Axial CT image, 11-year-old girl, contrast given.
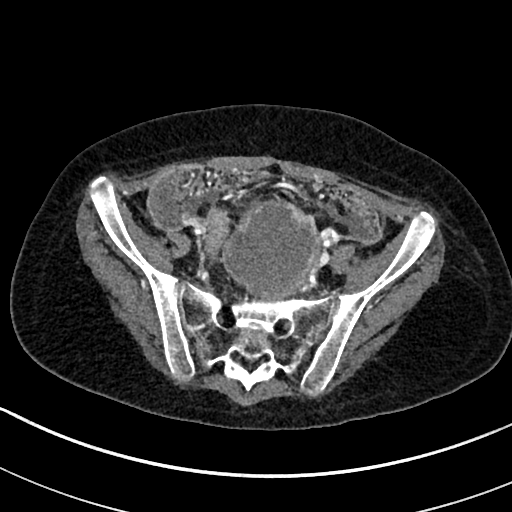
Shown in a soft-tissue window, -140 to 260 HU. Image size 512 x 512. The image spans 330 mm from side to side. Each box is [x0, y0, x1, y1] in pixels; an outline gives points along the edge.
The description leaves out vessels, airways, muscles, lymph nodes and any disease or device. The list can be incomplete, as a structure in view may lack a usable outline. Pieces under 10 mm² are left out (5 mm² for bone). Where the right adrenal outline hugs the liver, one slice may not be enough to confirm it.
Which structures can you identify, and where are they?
Large intestine: [205, 208, 229, 264]; [325, 202, 340, 217]
Uterus and cervix: outline 273,198 292,202 306,212 320,236 321,252 303,286 283,297 265,298 246,291 232,278 222,260 222,248 248,205
Bones: outline 100,177 107,177 110,181 119,214 136,249 152,267 177,280 174,284 174,291 177,294 176,305 181,330 193,363 191,377 186,378 172,372 166,358 160,319 149,280 143,270 110,237 96,209 90,187; outline 185,282 211,294 220,302 215,320 220,321 225,328 236,323 233,306 253,302 326,299 294,310 293,331 285,339 278,339 277,336 286,333 292,323 286,317 280,317 273,323 272,331 267,336 269,349 273,353 273,359 280,365 287,366 290,371 278,367 272,376 255,382 248,390 240,380 226,375 224,360 208,364 210,360 226,355 238,334 216,327 215,322 195,333 187,329 181,301 with a hole 258,348 268,353 271,359 251,373 232,358 236,351 248,358 257,357 259,355 252,352; outline 420,212 429,214 433,219 434,230 428,244 404,271 370,297 356,320 333,374 325,386 315,393 307,391 302,380 332,327 333,317 340,306 339,297 363,291 380,277 396,256 414,216
Skin surface: outline 236,104 277,104 351,116 429,156 467,189 487,218 511,273 511,342 492,369 449,395 406,411 332,427 258,431 211,427 151,415 71,385 46,371 29,356 12,324 12,275 28,228 64,168 92,144 130,126 178,112